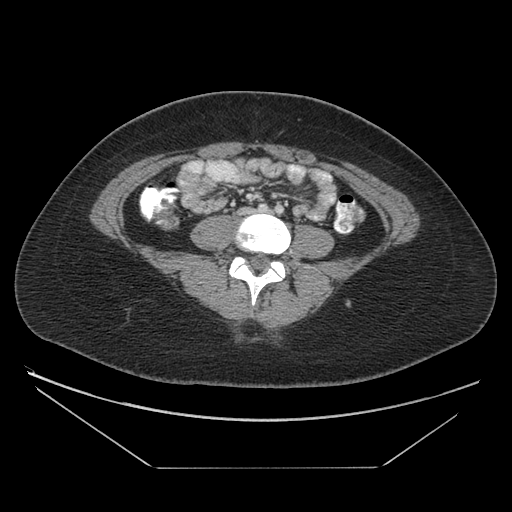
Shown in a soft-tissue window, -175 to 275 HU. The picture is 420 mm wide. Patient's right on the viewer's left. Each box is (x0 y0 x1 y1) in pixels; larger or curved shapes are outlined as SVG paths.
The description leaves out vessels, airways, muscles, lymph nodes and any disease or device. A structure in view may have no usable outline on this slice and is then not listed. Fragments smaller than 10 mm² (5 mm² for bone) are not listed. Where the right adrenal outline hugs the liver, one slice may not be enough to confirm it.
Pediatric CT, axial slice, 13-year-old female, with intravenous and oral contrast.
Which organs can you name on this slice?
Large bowel and small bowel.
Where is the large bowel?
At (139 183 179 229); (333 193 365 233).
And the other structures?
Small bowel: outline M240 156H266L274 162H293L329 172L335 185L336 199L328 208L326 218L317 220L298 217L292 213V208L300 204L311 208L318 199L320 189L307 174L301 183H292L285 171L276 177H266L248 185L219 183L203 199L225 196L228 200L222 209L211 213H197L181 205V189L176 183L181 164L197 159L232 162Z
Bone: outline M237 257L243 258L244 263L248 269L256 277H259L266 273L271 267V263L274 261L280 262L283 265L285 275L279 281L267 283L258 292L255 299V303L252 304L251 292L248 283L245 280L233 277L229 273L231 264L233 260Z; (240 213 290 253)
Body surface (skin): outline M227 90L284 92L334 104L382 128L421 157L461 202L493 257L497 288L491 313L484 325L461 345L398 373L364 383L321 389H233L155 383L95 363L36 335L24 322L16 302V264L31 226L62 180L105 136L133 118L176 100Z